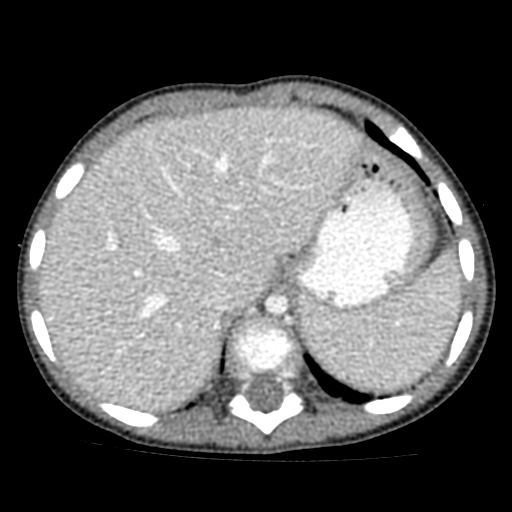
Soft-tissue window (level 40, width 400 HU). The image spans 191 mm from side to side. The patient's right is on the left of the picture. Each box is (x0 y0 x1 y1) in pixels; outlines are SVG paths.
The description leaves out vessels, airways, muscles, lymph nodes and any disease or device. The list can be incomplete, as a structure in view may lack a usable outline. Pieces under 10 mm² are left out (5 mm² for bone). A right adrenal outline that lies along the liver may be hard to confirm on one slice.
Transverse CT slice, male, 2 years old, with intravenous and oral contrast.
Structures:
Liver at outline M246 106L291 107L331 114L365 136V149L353 163L303 248L278 260L264 289L251 304L222 315L209 375L192 399L169 411L150 412L95 397L67 370L40 306V265L58 208L99 157L133 128L166 116Z. Vertebral canal at (246 372 282 410). Stomach: outline M366 152L386 156L411 177L425 203L433 240L421 266L401 287L361 307L337 308L290 285L283 278L313 238L350 173Z. Spleen: outline M445 239L452 245L457 258L461 299L449 341L433 366L412 383L386 392L352 387L327 371L315 357L304 335L296 294L300 292L340 311L372 306L398 292L425 270L439 255Z. Left lung at outline M368 123L376 127L390 143L409 157L415 166L376 140L368 132L366 128Z. The bone is at (29 230 45 268); (31 311 55 360); (56 164 83 198); (101 403 156 426); outline M291 393L295 394L300 399L299 404L302 407L301 409L296 414L282 420L268 433L262 431L252 422L234 414L232 412L233 408L230 405V403L236 396L241 395L253 411H259L264 414H268L270 412L278 410L281 407L284 398Z; (236 329 290 369); (240 372 253 386); (277 372 296 391); (365 395 411 414); (390 127 420 157); (438 183 461 224); (446 312 472 365); (459 239 474 280). Body surface (skin): outline M280 75L329 78L377 97L409 120L455 173L479 214L494 266V310L483 349L465 380L436 408L399 429L352 445L267 455L207 454L148 447L103 431L73 412L54 394L40 374L24 338L17 304V265L22 238L34 207L52 175L81 136L130 98L171 84L244 82Z.